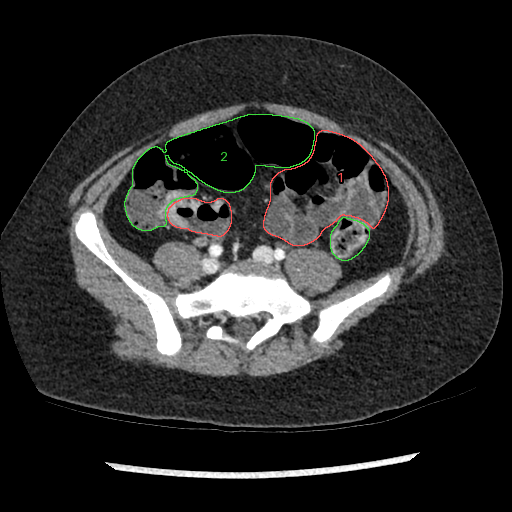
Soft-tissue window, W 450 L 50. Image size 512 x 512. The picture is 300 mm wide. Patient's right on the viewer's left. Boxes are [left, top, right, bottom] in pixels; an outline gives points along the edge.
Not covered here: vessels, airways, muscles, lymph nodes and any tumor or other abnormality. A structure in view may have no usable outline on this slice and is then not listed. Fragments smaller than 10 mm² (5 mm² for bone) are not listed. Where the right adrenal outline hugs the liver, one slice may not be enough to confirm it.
Axial CT, female, 6 years old, IV contrast given.
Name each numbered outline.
1: small intestine
2: large intestine
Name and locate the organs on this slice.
- Large intestine: outline 247,114 281,115 307,122 314,130 309,156 290,167 256,165 250,182 235,192 217,190 188,171 197,183 197,190 195,194 177,198 167,206 164,226 141,230 131,224 124,201 132,185 132,168 147,149 157,146 164,152 166,142 173,138; [330, 217, 369, 260]
- Small intestine: [167, 198, 231, 236]; outline 321,130 353,139 372,156 387,181 387,205 374,228 357,217 343,214 313,241 292,245 263,227 270,200 270,182 278,172 299,166 309,159 316,135
- Bones: outline 86,212 93,214 100,237 116,265 135,282 157,294 165,302 180,335 181,345 174,354 163,354 158,350 153,320 143,300 76,235 75,226 80,216; outline 227,274 254,275 261,276 266,281 283,281 307,301 310,309 296,320 283,323 273,335 252,349 246,345 273,317 268,311 261,310 237,316 223,309 189,317 180,315 175,304 179,294 204,290; [207, 326, 233, 341]; outline 386,275 389,277 390,282 386,290 381,295 365,302 350,312 337,326 328,339 322,342 316,340 313,335 319,326 321,311 354,296 373,285
- Skin surface: outline 234,34 312,38 343,46 370,58 417,95 440,123 463,160 497,242 503,279 501,308 493,335 480,356 465,371 425,399 341,425 292,429 224,427 143,419 73,405 46,395 30,375 1,298 1,229 64,133 108,85 139,63 170,48 199,39